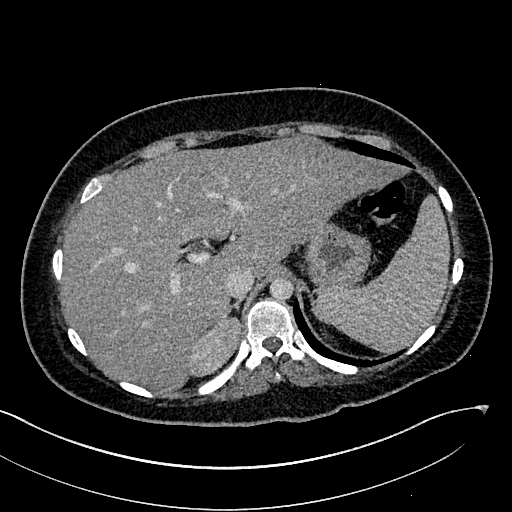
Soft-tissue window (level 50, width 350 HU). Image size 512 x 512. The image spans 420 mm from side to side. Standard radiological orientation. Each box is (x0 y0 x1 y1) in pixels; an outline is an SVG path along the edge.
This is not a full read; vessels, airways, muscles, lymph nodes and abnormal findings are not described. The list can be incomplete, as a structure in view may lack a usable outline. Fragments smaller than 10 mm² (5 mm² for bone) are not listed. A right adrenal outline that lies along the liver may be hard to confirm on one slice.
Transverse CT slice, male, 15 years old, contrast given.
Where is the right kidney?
At (190 317 240 376).
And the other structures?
- Liver: outline M295 135L315 136L339 148L399 164L409 170L347 199L263 277L257 278L244 267L231 270L225 282L226 309L222 317L195 340L189 359V376L179 388L166 392L151 391L107 375L89 355L67 320L62 305L64 249L79 209L120 173L161 156L183 150L236 147Z
- Right adrenal: (224 303 240 317)
- Vertebral canal: (262 336 282 351)
- Left lung: outline M296 307L299 309L303 317V321L309 329L311 335L321 345L338 356L349 358L352 360L363 361L365 363L354 364L333 359L331 357H327L319 353L306 340L304 334L298 326L296 318L294 316V309Z; outline M350 141L360 142L362 144H367L369 146L378 148L380 150H384L386 152L396 154L401 157L405 162L399 163L397 161H391L389 159H382L379 157H373L371 155L359 153L349 147Z
- Stomach: outline M328 221L364 237L369 243L371 256L368 266L360 281L353 287L334 291L321 290L314 283L308 271L306 244L309 238Z
- Left adrenal: (306 291 313 307)
- Spleen: outline M431 193L441 207L447 228L449 268L441 305L425 330L407 345L383 352L320 321L313 309L317 296L323 292L359 288L381 275L409 238L419 207Z
- Left kidney: outline M320 326L326 328L334 335L338 342L337 347L329 344L324 339L320 331Z
- Large bowel: (358 179 406 224)
- Bone: (53 250 62 278); outline M70 329H72L81 340L85 350V354L77 349L71 342L68 335V331Z; outline M96 182L101 186V188L90 198L83 202L81 200L86 187L90 183Z; outline M122 382H127L139 386L149 392L151 396L148 397L128 391L122 387Z; outline M243 341H245V343L249 347L247 350V354L237 364L232 374L219 387L213 391L204 394L200 393L199 389L203 385L221 374L234 362L240 349V345Z; outline M260 302H275L287 310L293 329L291 344L294 348L301 349L294 340V336L299 332L314 352L324 358L353 366L356 368L355 372L342 373L336 371L320 363L306 351L303 352L300 359L292 358L286 351L277 355L276 352L283 345L282 340L277 336L265 337L262 340V347L270 352L271 355H265L257 365L250 368L246 364L252 354V346L247 337L248 315L250 310Z; outline M431 326L434 327L433 333L416 349L408 353V351L418 338Z; outline M441 187L447 192L451 200L450 210L445 207L440 197L439 189Z; (452 259 463 282)
- Body surface (skin): outline M300 86L352 92L392 108L418 126L447 155L472 189L489 233L493 268L485 315L465 355L452 366L376 401L346 407L308 421H274L244 427L138 421L89 405L55 385L28 344L22 322L20 280L24 252L40 206L72 155L111 122L149 106L207 94Z